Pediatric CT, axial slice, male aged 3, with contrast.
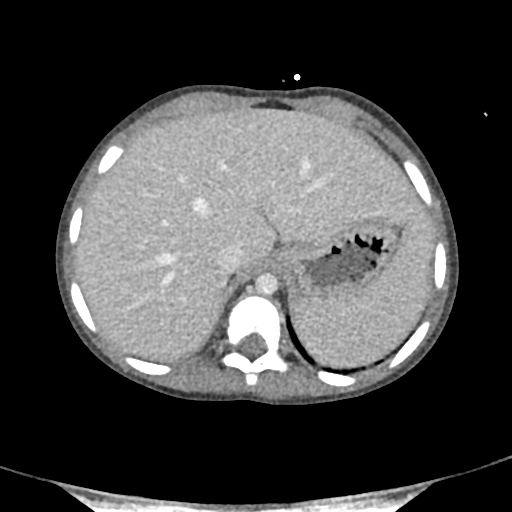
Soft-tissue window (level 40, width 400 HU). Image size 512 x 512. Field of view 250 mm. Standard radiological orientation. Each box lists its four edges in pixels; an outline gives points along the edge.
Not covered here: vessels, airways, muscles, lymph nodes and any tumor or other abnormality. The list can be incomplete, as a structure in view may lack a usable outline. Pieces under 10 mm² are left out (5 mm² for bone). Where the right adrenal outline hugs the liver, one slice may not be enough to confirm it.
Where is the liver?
Outline (226, 109) (296, 111) (354, 126) (384, 150) (413, 186) (424, 207) (414, 212) (402, 226) (359, 221) (341, 229) (320, 245) (278, 247) (233, 273) (225, 289) (219, 320) (205, 343) (192, 356) (166, 363) (133, 355) (114, 345) (101, 333) (80, 287) (75, 268) (75, 246) (85, 205) (98, 183) (145, 129) (175, 116); 124.5 cm².
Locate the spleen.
Outline (423, 209) (433, 218) (436, 241) (431, 290) (415, 326) (394, 349) (371, 363) (339, 368) (319, 364) (294, 329) (289, 293) (329, 297) (370, 283) (392, 258) (406, 222); 27.8 cm².
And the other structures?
- Spinal canal: left=240, top=333, right=266, bottom=358
- Esophagus: left=277, top=246, right=297, bottom=273
- Stomach: outline (361, 223) (384, 224) (398, 232) (394, 250) (382, 270) (364, 285) (341, 293) (313, 295) (301, 291) (294, 268) (296, 253) (305, 248) (323, 246) (343, 230); 12.4 cm²
- Bones: left=70, top=210, right=81, bottom=241; outline (74, 285) (78, 287) (81, 293) (93, 323) (92, 328) (84, 322) (74, 305) (72, 300) (72, 287); left=99, top=147, right=121, bottom=171; left=128, top=358, right=167, bottom=373; outline (251, 296) (267, 300) (277, 312) (279, 338) (276, 353) (285, 365) (282, 370) (268, 368) (259, 371) (255, 375) (256, 380) (253, 383) (247, 381) (246, 374) (242, 370) (228, 365) (224, 361) (228, 355) (235, 353) (252, 362) (263, 356) (268, 350) (266, 341) (255, 331) (248, 333) (234, 343) (228, 335) (232, 311) (241, 301); left=320, top=372, right=352, bottom=385; outline (423, 324) (427, 324) (427, 330) (420, 342) (404, 359) (396, 364) (393, 364) (392, 361) (398, 352) (418, 328); outline (407, 163) (410, 163) (415, 166) (423, 177) (429, 192) (428, 201) (421, 196) (411, 180) (406, 170); left=435, top=245, right=445, bottom=285
- Skin surface: outline (196, 84) (287, 91) (309, 86) (340, 88) (382, 108) (419, 147) (451, 213) (459, 269) (453, 304) (439, 336) (406, 373) (362, 395) (324, 403) (276, 405) (248, 400) (200, 401) (168, 395) (121, 375) (101, 361) (80, 338) (62, 302) (56, 277) (56, 236) (70, 189) (92, 151) (123, 118) (165, 92)